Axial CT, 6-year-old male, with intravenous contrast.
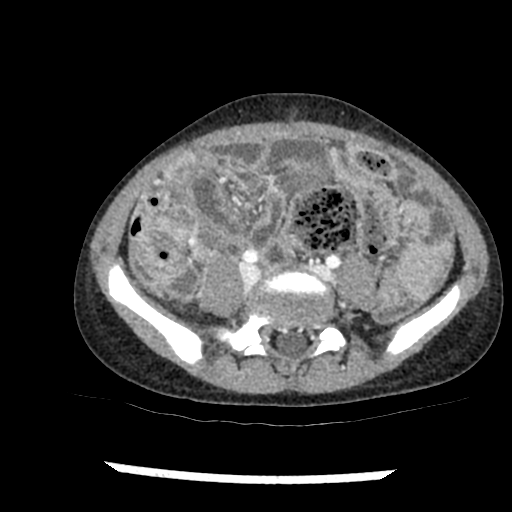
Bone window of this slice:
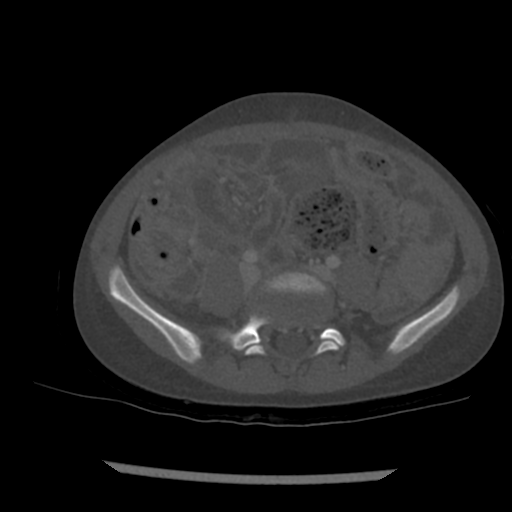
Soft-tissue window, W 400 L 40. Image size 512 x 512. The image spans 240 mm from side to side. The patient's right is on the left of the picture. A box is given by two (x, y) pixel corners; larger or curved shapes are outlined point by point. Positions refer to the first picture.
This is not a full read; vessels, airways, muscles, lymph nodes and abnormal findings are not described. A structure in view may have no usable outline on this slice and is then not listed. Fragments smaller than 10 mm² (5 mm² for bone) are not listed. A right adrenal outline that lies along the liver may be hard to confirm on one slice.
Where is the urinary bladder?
Outline (288, 161) (304, 162) (317, 166) (325, 173) (330, 182) (327, 184) (320, 184) (307, 188) (291, 197) (286, 198) (278, 190) (272, 175) (272, 170) (279, 164).
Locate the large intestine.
Outline (150, 233) (165, 236) (198, 271) (200, 282) (190, 303) (161, 299) (146, 290) (136, 278) (129, 258) (142, 238); outline (337, 183) (345, 184) (355, 194) (365, 197) (380, 211) (388, 241) (378, 257) (373, 258) (352, 247) (311, 257) (295, 249) (282, 233) (282, 224) (292, 198) (314, 187); outline (361, 147) (371, 148) (387, 154) (393, 161) (396, 168) (393, 179) (382, 179) (371, 175) (361, 169) (354, 161) (352, 155) (358, 148); outline (390, 264) (395, 268) (399, 283) (408, 292) (418, 296) (423, 303) (414, 311) (400, 319) (389, 323) (380, 323) (372, 318) (371, 313) (377, 303) (377, 290) (384, 268).
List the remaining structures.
Small intestine: outline (274, 136) (347, 140) (355, 145) (350, 155) (355, 166) (383, 181) (392, 182) (396, 177) (398, 167) (393, 157) (420, 175) (444, 203) (455, 223) (453, 261) (439, 288) (427, 300) (406, 288) (400, 281) (396, 266) (390, 261) (388, 229) (379, 206) (347, 183) (333, 181) (320, 166) (296, 159) (281, 161) (270, 169) (271, 179) (286, 203) (280, 233) (293, 250) (291, 264) (267, 269) (258, 253) (249, 247) (236, 261) (218, 252) (200, 269) (168, 236) (158, 231) (143, 234) (128, 254) (128, 230) (134, 207) (150, 179) (167, 163) (203, 144)
Skeleton: outline (115, 265) (121, 269) (134, 291) (148, 305) (163, 316) (187, 328) (198, 337) (201, 342) (200, 358) (193, 363) (183, 360) (152, 324) (110, 295) (108, 277) (109, 271); outline (254, 314) (258, 317) (267, 318) (268, 322) (261, 325) (257, 330) (261, 339) (260, 344) (263, 347) (265, 353) (254, 353) (247, 355) (244, 353) (242, 349) (234, 349) (229, 341) (226, 338) (222, 339) (221, 336) (226, 331) (234, 333) (239, 330) (249, 320) (250, 316); outline (294, 272) (305, 273) (310, 276) (314, 276) (325, 287) (325, 289) (320, 293) (314, 291) (278, 291) (271, 287) (269, 289) (267, 288) (270, 285) (282, 279) (288, 273); outline (327, 327) (335, 328) (341, 334) (344, 340) (344, 344) (336, 350) (326, 350) (321, 353) (314, 354) (318, 345) (321, 342) (319, 335); outline (454, 286) (458, 287) (459, 297) (454, 308) (445, 318) (430, 328) (409, 347) (395, 354) (388, 351) (388, 346) (397, 331) (403, 325) (425, 313) (439, 303)
Outer skin contour: outline (279, 92) (324, 95) (367, 112) (428, 153) (475, 203) (497, 249) (503, 301) (499, 326) (491, 344) (463, 373) (418, 391) (342, 405) (288, 408) (220, 406) (183, 401) (141, 388) (108, 368) (87, 345) (76, 319) (74, 282) (84, 239) (108, 194) (148, 153) (207, 113) (243, 97)